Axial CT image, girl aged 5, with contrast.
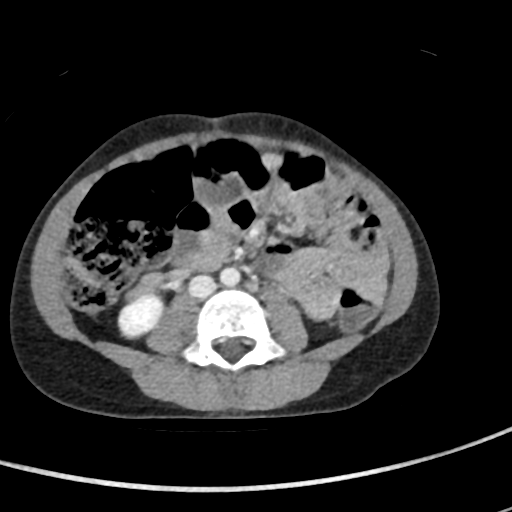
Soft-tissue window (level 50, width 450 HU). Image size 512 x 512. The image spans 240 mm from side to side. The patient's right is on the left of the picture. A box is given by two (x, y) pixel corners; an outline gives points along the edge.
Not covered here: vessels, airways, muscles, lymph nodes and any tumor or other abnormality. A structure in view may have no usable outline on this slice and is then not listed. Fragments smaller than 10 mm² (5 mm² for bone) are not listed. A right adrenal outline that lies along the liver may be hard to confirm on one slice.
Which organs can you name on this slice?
Small bowel, large bowel and right kidney.
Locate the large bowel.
Outline (181, 144) (191, 146) (194, 152) (194, 196) (177, 214) (170, 255) (158, 267) (143, 273) (124, 289) (117, 301) (105, 311) (89, 313) (71, 306) (58, 286) (58, 259) (70, 221) (86, 191) (97, 178) (117, 166); outline (284, 150) (317, 154) (345, 174) (378, 215) (385, 234) (384, 245) (375, 251) (364, 252) (347, 242) (326, 245) (316, 241) (308, 230) (311, 192) (307, 188) (294, 192) (278, 175); (338, 287)-(380, 334); area 48.6 cm².
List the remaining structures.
- Small bowel: outline (221, 136) (284, 147) (279, 155) (276, 174) (293, 194) (305, 190) (310, 194) (305, 233) (297, 237) (276, 228) (280, 221) (293, 227) (297, 218) (275, 201) (270, 205) (269, 220) (256, 219) (231, 252) (221, 259) (220, 267) (210, 271) (176, 267) (170, 259) (175, 247) (177, 219) (196, 197) (196, 144); outline (278, 241) (302, 248) (345, 243) (366, 255) (386, 248) (389, 267) (383, 304) (347, 285) (339, 290) (336, 310) (329, 320) (311, 317) (276, 281) (264, 277) (256, 268) (254, 259); area 39.0 cm²
- Right kidney: (118, 295)-(162, 338); area 3.2 cm²
- Bone: outline (224, 290) (244, 292) (257, 302) (264, 312) (269, 336) (283, 349) (282, 355) (268, 359) (262, 364) (247, 364) (237, 369) (223, 368) (214, 363) (200, 365) (187, 359) (184, 350) (197, 339) (200, 312) (212, 296) with a hole (226, 335) (245, 335) (253, 338) (256, 345) (238, 362) (230, 365) (210, 345) (212, 339)
- Body surface (skin): outline (236, 112) (270, 112) (307, 124) (364, 164) (406, 205) (429, 247) (439, 289) (437, 325) (425, 352) (410, 369) (361, 403) (340, 411) (314, 415) (247, 420) (123, 419) (75, 409) (50, 398) (28, 379) (20, 367) (12, 347) (9, 325) (10, 297) (18, 257) (38, 214) (90, 154) (131, 124) (161, 114) (221, 115)